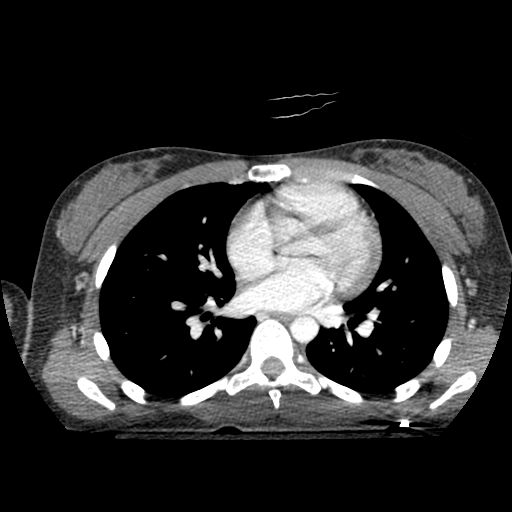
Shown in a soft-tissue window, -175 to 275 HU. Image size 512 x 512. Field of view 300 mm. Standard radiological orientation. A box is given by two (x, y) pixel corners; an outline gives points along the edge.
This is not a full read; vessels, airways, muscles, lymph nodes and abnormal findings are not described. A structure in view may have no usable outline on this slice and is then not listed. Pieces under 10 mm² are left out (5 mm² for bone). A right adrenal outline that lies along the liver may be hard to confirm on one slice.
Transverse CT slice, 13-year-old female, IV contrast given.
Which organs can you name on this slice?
Spinal canal, right lung, left lung, heart, esophagus, right breast and left breast.
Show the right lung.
Outline (247, 182) (263, 187) (245, 199) (227, 227) (225, 258) (233, 275) (231, 296) (225, 299) (205, 293) (204, 301) (193, 309) (179, 299) (169, 302) (174, 312) (188, 312) (183, 323) (194, 341) (199, 340) (205, 328) (210, 327) (217, 343) (224, 335) (223, 328) (218, 325) (221, 320) (253, 317) (255, 323) (247, 344) (231, 368) (202, 387) (180, 395) (148, 391) (125, 375) (115, 363) (102, 330) (100, 295) (116, 253) (138, 224) (173, 194) (208, 184) (239, 186) with a hole (200, 242) (205, 246) (201, 252) (206, 256) (207, 248) (212, 247) (224, 274) (221, 280) (197, 268) (195, 254) with a hole (156, 253) (164, 253) (168, 261) (162, 261) (155, 256).
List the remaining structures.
- Spinal canal: outline (271, 356) (278, 358) (285, 368) (274, 379) (267, 376) (260, 369) (262, 363)
- Left lung: outline (358, 185) (382, 192) (409, 215) (437, 258) (447, 302) (445, 327) (431, 358) (408, 379) (380, 391) (355, 389) (332, 379) (314, 366) (306, 352) (308, 345) (323, 331) (340, 330) (347, 345) (353, 348) (355, 335) (365, 340) (378, 324) (385, 324) (380, 318) (382, 310) (377, 305) (366, 311) (348, 311) (345, 308) (372, 285) (384, 259) (380, 222) (372, 206) (357, 190) with a hole (392, 275) (398, 286) (394, 292) (388, 288) (379, 293) (373, 290)
- Heart: outline (319, 181) (346, 186) (359, 195) (373, 213) (381, 244) (381, 258) (373, 278) (355, 297) (309, 311) (283, 312) (260, 308) (243, 317) (231, 315) (227, 308) (237, 284) (227, 255) (227, 240) (236, 215) (250, 199) (267, 194) (280, 184) (304, 185)
- Esophagus: (270, 312)-(292, 321)
- Right breast: outline (169, 153) (177, 158) (175, 166) (165, 171) (158, 181) (137, 189) (116, 203) (98, 222) (77, 257) (71, 259) (64, 256) (56, 240) (56, 219) (63, 207) (99, 168) (108, 163) (130, 162)
- Left breast: outline (356, 147) (397, 147) (415, 150) (458, 172) (473, 188) (482, 206) (486, 226) (482, 244) (478, 248) (472, 246) (452, 214) (414, 182) (353, 161) (350, 154)
- Bones: outline (81, 377) (85, 377) (93, 382) (100, 392) (114, 405) (113, 409) (110, 409) (94, 399) (88, 397) (78, 387) (77, 382); outline (96, 332) (102, 335) (108, 347) (108, 355) (105, 360) (99, 356) (93, 342) (93, 336); outline (112, 245) (115, 246) (115, 253) (100, 285) (97, 287) (95, 284) (95, 275) (97, 268) (104, 254); outline (124, 381) (129, 381) (139, 386) (143, 390) (143, 403) (137, 402) (124, 392) (122, 388) (122, 383); outline (271, 319) (276, 320) (286, 331) (287, 340) (293, 349) (292, 361) (299, 371) (311, 374) (316, 380) (323, 377) (349, 388) (359, 395) (361, 401) (349, 402) (336, 395) (328, 385) (321, 387) (317, 393) (313, 394) (292, 383) (273, 386) (252, 383) (233, 394) (228, 393) (224, 388) (218, 389) (195, 404) (182, 404) (182, 398) (188, 394) (224, 378) (229, 381) (236, 374) (245, 371) (252, 362) (250, 352) (252, 336) (263, 321) with a hole (270, 356) (279, 358) (285, 366) (274, 382) (269, 382) (260, 369) (262, 362); outline (275, 164) (284, 164) (287, 166) (290, 171) (289, 175) (284, 176) (278, 180) (270, 181) (251, 179) (248, 176) (250, 168) (253, 166) (266, 166); (269, 390)-(280, 407); (352, 174)-(374, 185); outline (411, 380) (418, 381) (418, 388) (412, 395) (404, 400) (395, 401) (397, 397) (396, 388); outline (468, 371) (472, 371) (476, 377) (474, 383) (468, 389) (454, 393) (434, 408) (430, 407) (430, 405) (444, 394) (459, 377); outline (445, 339) (450, 339) (450, 350) (444, 362) (438, 367) (435, 364) (434, 354) (438, 346); outline (444, 266) (446, 266) (451, 271) (456, 283) (457, 302) (455, 305) (452, 305) (446, 292) (442, 273) (442, 268)
- Skin surface: outline (367, 139) (410, 140) (436, 148) (459, 161) (491, 195) (510, 246) (510, 289) (495, 346) (467, 400) (444, 427) (69, 428) (57, 417) (40, 394) (20, 356) (6, 313) (2, 286) (6, 282) (22, 288) (30, 285) (48, 214) (60, 193) (80, 173) (117, 154) (143, 148) (177, 146) (261, 155) (307, 151)